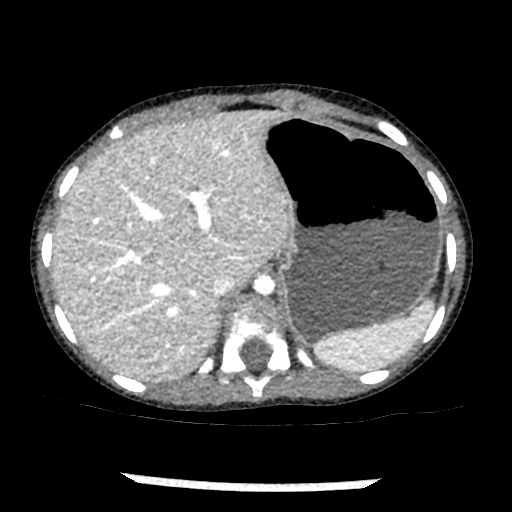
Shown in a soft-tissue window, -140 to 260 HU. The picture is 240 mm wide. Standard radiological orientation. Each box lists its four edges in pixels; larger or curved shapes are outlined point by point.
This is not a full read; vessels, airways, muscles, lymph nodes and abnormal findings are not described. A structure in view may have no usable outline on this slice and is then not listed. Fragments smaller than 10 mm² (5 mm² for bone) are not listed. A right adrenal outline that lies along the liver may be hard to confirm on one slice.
CT, axial slice, 5-year-old female, with intravenous contrast.
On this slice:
| Structure | Location |
|---|---|
| Spinal canal | outline (253, 340) (265, 342) (270, 348) (271, 351) (269, 360) (262, 367) (250, 367) (246, 365) (240, 358) (240, 348) (245, 343) |
| Liver | outline (242, 110) (289, 112) (268, 124) (260, 138) (261, 151) (285, 198) (287, 235) (276, 251) (245, 280) (236, 282) (228, 274) (215, 279) (213, 291) (219, 297) (215, 329) (203, 358) (194, 369) (166, 381) (145, 381) (120, 374) (87, 350) (69, 324) (56, 296) (53, 242) (64, 201) (84, 167) (120, 140) (154, 126) |
| Spleen | outline (431, 296) (435, 298) (435, 308) (428, 324) (411, 347) (385, 367) (371, 371) (348, 371) (323, 362) (313, 353) (316, 346) (332, 336) (403, 318) |
| Stomach | outline (289, 116) (323, 122) (385, 142) (404, 152) (433, 190) (442, 223) (441, 252) (435, 277) (410, 310) (376, 325) (329, 335) (309, 347) (294, 333) (286, 312) (284, 288) (278, 270) (288, 256) (289, 205) (282, 183) (262, 146) (265, 130) |
| Bones | left=41, top=233, right=52, bottom=266; left=55, top=305, right=76, bottom=342; left=59, top=167, right=78, bottom=196; left=110, top=126, right=122, bottom=138; left=113, top=375, right=145, bottom=392; left=199, top=358, right=212, bottom=373; outline (235, 313) (238, 314) (237, 317) (239, 319) (245, 315) (249, 322) (263, 324) (261, 329) (265, 334) (269, 334) (275, 329) (275, 332) (287, 346) (289, 366) (286, 369) (273, 370) (268, 367) (267, 364) (273, 352) (273, 348) (263, 336) (261, 337) (258, 334) (254, 334) (245, 337) (244, 341) (238, 348) (238, 355) (245, 368) (234, 372) (225, 372) (222, 370) (221, 366) (224, 346) (232, 331); left=245, top=376, right=269, bottom=396; left=298, top=350, right=312, bottom=366; left=360, top=370, right=388, bottom=384; left=379, top=122, right=406, bottom=145; left=423, top=306, right=444, bottom=341; left=427, top=171, right=446, bottom=203; left=446, top=234, right=456, bottom=271 |
| Skin surface | outline (266, 83) (318, 86) (361, 97) (395, 117) (433, 153) (459, 194) (471, 230) (471, 275) (461, 309) (441, 344) (415, 370) (377, 393) (348, 403) (181, 412) (126, 398) (84, 372) (65, 353) (44, 319) (30, 268) (32, 227) (41, 199) (65, 160) (104, 124) (134, 104) (189, 88) |